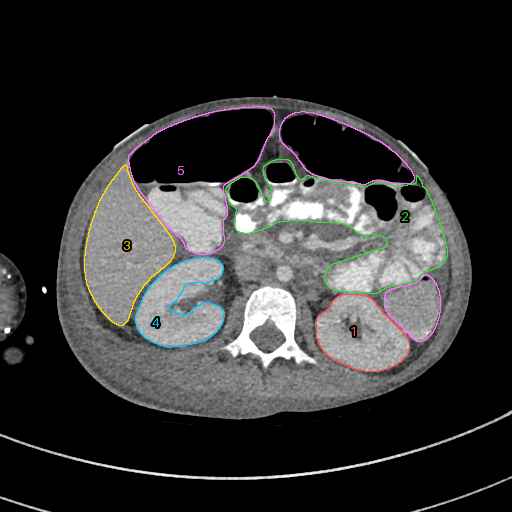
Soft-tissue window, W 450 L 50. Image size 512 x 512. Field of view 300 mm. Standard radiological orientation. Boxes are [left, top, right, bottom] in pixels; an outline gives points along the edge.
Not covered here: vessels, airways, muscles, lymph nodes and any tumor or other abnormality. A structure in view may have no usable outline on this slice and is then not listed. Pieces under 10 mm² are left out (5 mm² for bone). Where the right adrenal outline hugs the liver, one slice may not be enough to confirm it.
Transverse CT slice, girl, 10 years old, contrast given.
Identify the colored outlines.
1: left kidney
2: small intestine
3: liver
4: right kidney
5: large intestine
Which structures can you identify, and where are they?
Spinal canal: [250, 326, 283, 351]
Liver: outline 125,164 135,189 171,236 175,252 171,260 143,286 128,320 118,325 101,311 88,289 84,255 98,202
Duodenum: outline 257,233 268,234 289,251 318,257 324,264 324,269 310,271 292,265 279,263 266,257 242,253 239,250 240,241 246,236
Small intestine: outline 275,159 290,160 300,179 309,175 361,187 374,182 398,186 412,184 417,175 429,194 443,231 447,247 445,260 414,281 376,293 330,288 324,276 331,264 382,248 386,239 376,234 361,235 342,223 307,220 280,221 250,233 237,231 234,227 236,209 228,201 226,186 241,176 250,177 268,201 271,189 262,169
Large intestine: outline 253,106 271,108 275,115 274,125 255,165 223,186 227,205 223,245 206,254 189,251 137,188 130,172 128,155 156,132 183,120 217,110; outline 300,111 332,118 379,140 407,164 414,180 400,184 373,180 360,184 310,173 279,138 279,128 284,118; outline 425,274 434,280 439,290 440,312 433,332 426,339 416,341 387,313 384,307 384,295 387,290 414,283
Right kidney: outline 200,257 218,260 223,266 221,275 207,283 187,283 169,308 184,315 203,302 215,304 223,310 220,327 203,341 179,346 167,347 145,338 136,326 135,315 147,289 170,267
Left kidney: outline 341,294 368,296 406,335 409,351 400,362 380,371 364,371 344,365 322,350 316,338 316,318
Bones: outline 266,286 284,290 292,297 295,305 294,341 297,347 313,361 302,359 298,362 293,355 288,358 276,356 265,366 262,358 257,354 242,353 239,349 234,355 226,347 242,331 246,304 251,295 with a hole 270,315 283,332 286,340 271,353 264,354 249,338 249,333
Skin surface: [1, 255, 25, 361]; outline 272,97 301,100 353,116 401,143 422,162 449,200 469,250 471,286 461,325 446,351 416,378 378,397 334,409 235,421 174,415 131,403 108,390 83,367 60,325 56,272 62,232 72,200 95,166 136,130 203,104